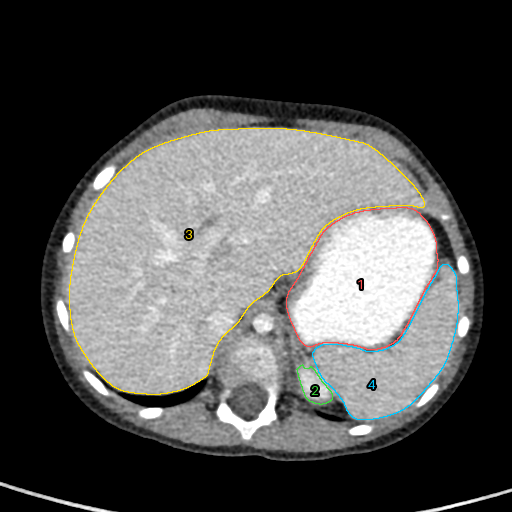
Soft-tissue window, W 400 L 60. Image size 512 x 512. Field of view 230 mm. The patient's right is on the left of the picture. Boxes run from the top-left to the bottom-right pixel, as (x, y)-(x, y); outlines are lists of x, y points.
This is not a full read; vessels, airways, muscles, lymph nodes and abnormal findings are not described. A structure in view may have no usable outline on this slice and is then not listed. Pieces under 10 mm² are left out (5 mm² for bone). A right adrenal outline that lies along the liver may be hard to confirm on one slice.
Axial CT image, female aged 5, contrast given.
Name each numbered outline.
1: stomach
2: left kidney
3: liver
4: spleen
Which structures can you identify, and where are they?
- Liver: outline (238, 128) (296, 129) (368, 144) (414, 185) (423, 198) (424, 206) (367, 207) (334, 219) (321, 230) (301, 267) (281, 275) (221, 338) (205, 377) (186, 388) (167, 393) (120, 390) (107, 382) (89, 362) (76, 341) (70, 319) (70, 275) (86, 217) (116, 174) (142, 152) (191, 134)
- Left adrenal gland: outline (285, 329) (289, 330) (293, 334) (306, 358) (307, 366) (299, 352) (299, 363) (295, 365) (293, 359) (291, 335)
- Stomach: outline (396, 207) (412, 208) (427, 221) (435, 237) (438, 259) (437, 269) (401, 335) (393, 343) (377, 349) (337, 342) (323, 342) (310, 347) (304, 345) (290, 321) (286, 297) (320, 235) (332, 223) (354, 212)
- Left kidney: outline (302, 364) (305, 368) (311, 366) (331, 391) (332, 399) (330, 401) (319, 404) (309, 401) (305, 397) (296, 369)
- Spleen: outline (442, 264) (448, 264) (456, 275) (458, 300) (455, 333) (443, 367) (404, 409) (373, 419) (352, 417) (339, 396) (321, 377) (312, 352) (322, 344) (342, 344) (377, 351) (396, 343)
- Bones: (57, 300)-(68, 329); (63, 233)-(74, 252); (84, 371)-(107, 394); (93, 166)-(114, 189); (140, 408)-(162, 418); outline (274, 385) (274, 412) (276, 416) (275, 419) (266, 425) (261, 425) (258, 427) (248, 439) (245, 439) (242, 436) (241, 432) (234, 425) (222, 421) (217, 414) (219, 406) (222, 403) (224, 403) (234, 415) (243, 421) (251, 422) (255, 420) (268, 403) (268, 399) (270, 396) (268, 388); (349, 425)-(371, 434); (417, 384)-(437, 406); (457, 316)-(469, 336); (458, 256)-(468, 273)
- Skin surface: outline (202, 95) (330, 104) (375, 115) (394, 125) (416, 144) (455, 198) (475, 241) (482, 267) (484, 306) (481, 333) (473, 359) (457, 388) (434, 415) (406, 437) (374, 451) (318, 462) (201, 455) (163, 445) (108, 423) (76, 396) (62, 376) (46, 338) (40, 304) (42, 259) (52, 226) (75, 185) (106, 150) (161, 108)